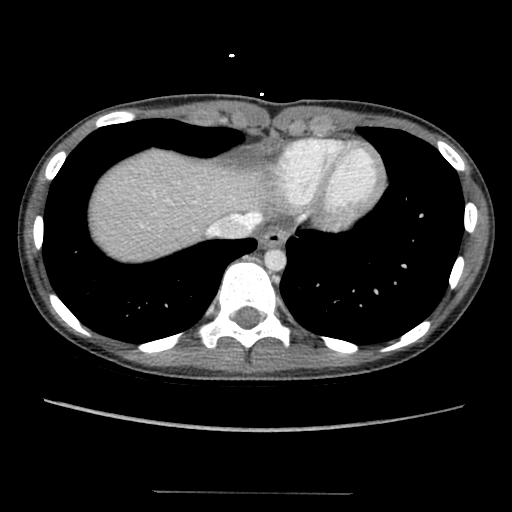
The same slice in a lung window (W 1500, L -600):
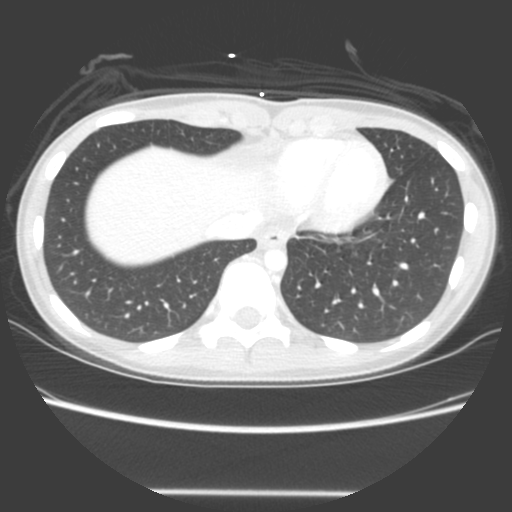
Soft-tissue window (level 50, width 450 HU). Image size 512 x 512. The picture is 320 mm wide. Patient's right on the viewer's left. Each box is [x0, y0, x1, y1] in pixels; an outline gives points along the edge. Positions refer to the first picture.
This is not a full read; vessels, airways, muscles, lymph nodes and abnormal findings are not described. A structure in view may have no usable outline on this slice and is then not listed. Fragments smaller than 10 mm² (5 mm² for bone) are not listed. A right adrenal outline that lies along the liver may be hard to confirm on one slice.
Transverse CT slice, female, 16 years old, with intravenous and oral contrast.
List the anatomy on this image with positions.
- Spinal canal: [235, 307, 259, 328]
- Right lung: outline 139,120 176,120 200,128 230,128 237,131 241,139 212,155 195,155 171,147 149,145 114,161 97,176 85,204 85,229 93,246 108,260 122,266 151,264 212,240 250,238 255,241 255,247 224,267 215,294 193,324 164,337 136,342 95,331 60,298 44,262 44,214 56,175 86,137 105,126
- Left lung: outline 361,128 400,130 426,142 455,171 463,199 463,230 447,284 437,304 428,315 400,335 371,343 356,343 311,331 292,314 280,290 288,265 286,243 291,238 302,238 299,233 303,230 334,235 350,232 374,212 392,183 382,155 359,131
- Heart: outline 320,134 343,134 367,142 379,155 384,168 384,185 375,204 361,218 341,228 318,227 283,214 273,206 261,186 263,166 274,150 288,141
- Esophagus: [260, 226, 287, 247]
- Liver: outline 151,149 174,152 223,168 258,168 261,208 226,213 206,227 203,238 166,255 139,262 115,259 104,252 92,236 88,219 89,201 97,183 109,169 126,158
- Skeleton: [33, 216, 43, 248]; outline 59,152 63,152 65,154 65,158 55,175 49,179 45,175 46,167 50,160; outline 52,295 55,296 68,309 78,321 79,325 88,333 88,335 74,329 61,318 51,304 50,296; [96, 112, 133, 126]; outline 177,334 180,335 177,338 176,342 166,350 149,353 142,351 139,348 142,344; outline 242,262 251,262 267,274 275,296 273,314 289,331 287,345 281,339 272,336 261,337 248,347 232,336 220,336 213,347 207,347 204,343 200,330 211,323 221,309 219,293 224,276 232,265 with a hole 244,305 257,308 266,313 267,317 251,329 241,328 228,316; [323, 337, 356, 353]; outline 423,322 428,322 429,327 426,332 416,340 394,349 387,351 382,350 397,343 402,336; outline 440,141 447,144 461,158 464,163 464,168 462,170 455,168 443,156 438,147 438,142; outline 459,257 463,259 463,268 457,283 454,287 452,287 449,279 454,264; [464, 203, 477, 232]
- Outer skin contour: outline 176,94 237,94 278,102 355,100 403,110 441,129 466,152 479,170 494,212 495,236 491,258 483,281 467,308 433,344 407,361 373,373 334,379 252,382 174,379 120,367 70,342 40,313 22,273 18,252 18,216 26,185 47,150 87,117 118,104